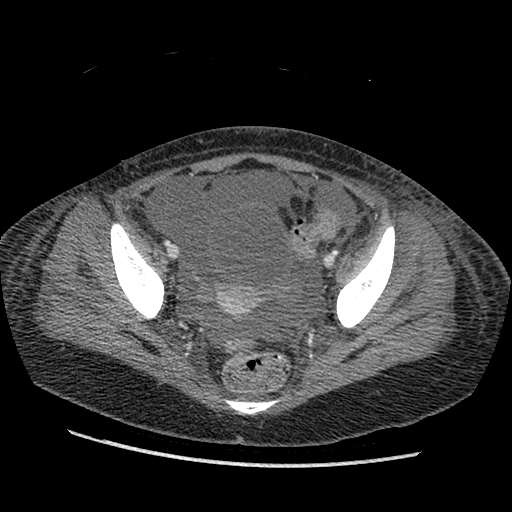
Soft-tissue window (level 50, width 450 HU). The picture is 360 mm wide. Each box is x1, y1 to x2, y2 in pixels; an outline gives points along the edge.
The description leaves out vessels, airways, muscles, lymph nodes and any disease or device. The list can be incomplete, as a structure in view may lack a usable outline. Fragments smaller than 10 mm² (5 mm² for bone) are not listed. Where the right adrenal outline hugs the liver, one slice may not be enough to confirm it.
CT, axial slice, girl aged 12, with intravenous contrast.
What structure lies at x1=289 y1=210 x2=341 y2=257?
Large intestine.
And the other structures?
- Urinary bladder: outline [249, 204, 261, 204, 271, 209, 281, 220, 290, 245, 286, 273, 270, 283, 253, 286, 236, 285, 222, 280, 212, 265, 209, 250, 210, 232, 219, 217, 228, 210]; 27.4 cm²
- Rectum: outline [242, 342, 264, 344, 287, 355, 290, 361, 289, 373, 277, 391, 260, 397, 246, 397, 229, 391, 222, 385, 221, 371, 228, 350, 232, 345]; 15.4 cm²
- Bones: outline [114, 224, 119, 224, 123, 228, 138, 253, 162, 281, 164, 288, 162, 304, 158, 312, 151, 318, 147, 318, 132, 305, 119, 284, 111, 251, 110, 232]; x1=227 y1=400 x2=275 y2=413; outline [389, 227, 392, 227, 394, 232, 394, 254, 387, 283, 364, 317, 352, 327, 346, 327, 337, 316, 336, 303, 338, 294, 367, 265, 377, 249, 381, 237]
- Skin surface: outline [230, 126, 300, 130, 357, 149, 420, 184, 490, 246, 510, 275, 510, 295, 491, 354, 475, 386, 465, 398, 412, 425, 383, 429, 339, 443, 316, 447, 245, 447, 187, 441, 137, 429, 56, 397, 34, 381, 16, 344, 1, 296, 1, 234, 35, 207, 127, 158, 188, 134]